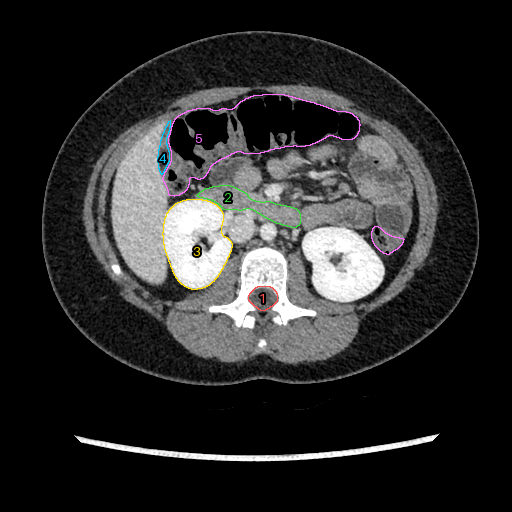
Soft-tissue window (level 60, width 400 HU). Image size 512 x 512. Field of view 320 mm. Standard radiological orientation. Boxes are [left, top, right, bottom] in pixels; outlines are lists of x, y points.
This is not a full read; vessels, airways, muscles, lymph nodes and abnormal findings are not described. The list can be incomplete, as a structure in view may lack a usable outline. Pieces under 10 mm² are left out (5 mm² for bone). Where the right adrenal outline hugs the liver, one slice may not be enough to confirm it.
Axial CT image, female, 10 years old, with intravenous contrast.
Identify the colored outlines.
1: vertebral canal
2: duodenum
3: right kidney
4: gallbladder
5: large bowel
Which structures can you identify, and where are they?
Vertebral canal: [248, 286, 277, 310]. The liver is at outline 163,121 165,124 157,145 156,166 166,191 167,208 160,229 166,275 161,283 151,284 133,273 120,253 112,227 112,190 125,154. Gallbladder at outline 170,120 170,127 166,138 166,143 169,151 169,161 163,173 161,174 157,162 158,149 164,129 168,121. Pancreas at [250, 193, 264, 200]. Duodenum at outline 219,185 233,186 245,192 251,199 256,201 270,201 276,204 296,208 300,213 300,223 296,227 276,223 249,208 242,210 223,209 214,201 196,195 205,188. Small bowel at [209, 155, 262, 191]; outline 364,133 385,138 411,177 414,187 410,204 412,215 405,235 393,235 378,224 365,229 337,224 304,229 302,206 361,196 349,170 342,161 331,158 302,166 281,179 275,179 268,173 266,162 270,157 279,157 292,149 303,150 337,140 354,141. Large bowel at outline 262,94 284,94 350,112 359,120 359,131 352,139 329,135 305,146 285,146 260,153 237,151 214,163 203,178 191,177 184,192 169,195 162,177 171,160 168,136 174,119 196,108 231,109 245,98; outline 374,226 380,227 386,233 392,236 403,238 404,239 402,244 389,254 383,253 374,245 372,241 371,231. The right kidney is at outline 186,199 202,199 216,204 223,213 221,232 232,243 229,256 218,276 209,285 197,289 188,288 177,280 163,244 162,232 166,213 175,203. Left kidney: outline 324,226 338,226 354,231 379,257 384,274 372,292 359,299 344,302 327,299 315,290 311,279 313,265 304,256 302,239 307,232. Bone: [112, 265, 119, 273]; outline 259,248 270,248 283,256 286,262 285,285 288,300 299,308 314,311 315,315 302,315 288,319 285,324 277,323 274,318 279,314 272,308 279,297 273,288 265,285 255,287 247,297 254,308 246,313 247,316 254,319 252,327 237,326 235,320 228,314 209,310 211,306 229,304 237,298 241,287 243,259 249,252. The body surface (skin) is at outline 251,30 300,34 347,48 388,72 429,109 451,137 469,174 479,223 475,264 461,298 429,334 403,353 359,373 317,383 256,379 227,385 195,385 162,379 125,365 104,352 78,329 61,306 48,275 42,247 46,185 56,156 73,126 122,77 148,60 184,44 217,34.